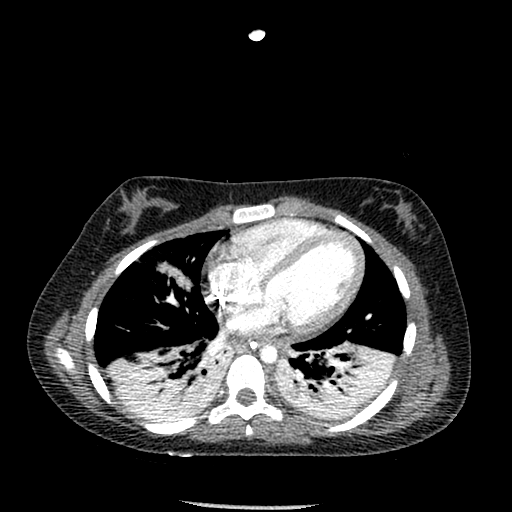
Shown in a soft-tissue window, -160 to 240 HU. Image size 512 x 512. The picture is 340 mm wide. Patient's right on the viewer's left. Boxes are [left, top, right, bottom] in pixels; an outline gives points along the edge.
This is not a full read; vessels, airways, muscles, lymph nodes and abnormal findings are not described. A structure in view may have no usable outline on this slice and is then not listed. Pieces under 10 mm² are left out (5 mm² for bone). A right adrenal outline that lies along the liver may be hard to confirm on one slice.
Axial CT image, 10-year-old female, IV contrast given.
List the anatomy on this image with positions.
| Organ or tissue | Where |
|---|---|
| Spinal canal | [237, 388, 255, 405] |
| Right lung | outline 215,231 223,234 207,252 199,278 203,302 217,323 214,336 131,351 101,365 94,349 98,312 120,275 145,254 155,252 159,257 153,256 154,268 165,277 165,283 188,293 194,283 179,267 162,257 160,246 171,240 with a hole 171,287 180,303 177,308 162,301 with a hole 157,320 168,328 163,330 156,326 |
| Left lung | outline 366,246 390,272 405,307 405,330 401,351 394,353 347,338 320,349 296,348 297,344 312,340 332,327 356,299 366,272 |
| Heart | outline 278,217 318,221 353,236 364,257 363,276 357,293 336,318 304,335 270,338 231,331 216,319 204,299 201,274 206,257 215,244 233,230 |
| Esophagus | [243, 337, 260, 351] |
| Right breast | outline 139,176 213,182 219,186 220,195 211,209 193,219 150,233 96,261 78,260 74,255 74,245 92,214 120,185 |
| Left breast | outline 327,177 377,178 412,190 426,205 441,232 447,251 446,261 438,267 422,267 372,227 340,209 302,197 296,191 296,185 301,181 |
| Bones | [58, 349, 72, 367]; [85, 308, 97, 339]; outline 90,366 93,366 96,369 103,380 108,392 109,401 105,400 100,395 92,383 89,374; outline 150,241 153,242 151,245 121,271 117,273 116,272 116,268 124,257 136,248; [146, 418, 193, 434]; outline 245,354 257,360 260,364 264,376 263,399 267,404 279,410 281,418 273,419 264,413 257,413 248,419 244,419 239,414 230,414 217,423 211,423 208,417 211,411 224,404 229,397 227,375 230,366 with a hole 243,387 251,388 257,396 257,400 249,406 243,406 235,399 237,392; [234, 205, 274, 223]; [246, 426, 252, 434]; outline 394,383 396,385 391,397 372,416 364,422 352,428 340,431 330,431 333,427 348,422 357,414 369,408 384,391; outline 339,215 362,230 369,237 369,241 365,240 347,227 338,223 335,219; outline 395,267 400,269 407,282 410,292 407,297 402,293 398,285 394,274; [404, 324, 416, 352] |
| Skin surface | outline 140,176 175,176 214,182 359,176 395,182 417,194 433,214 445,239 469,329 469,387 453,418 437,433 409,447 378,455 351,457 158,455 112,443 74,422 49,397 32,369 26,345 30,317 44,286 93,212 122,183 |